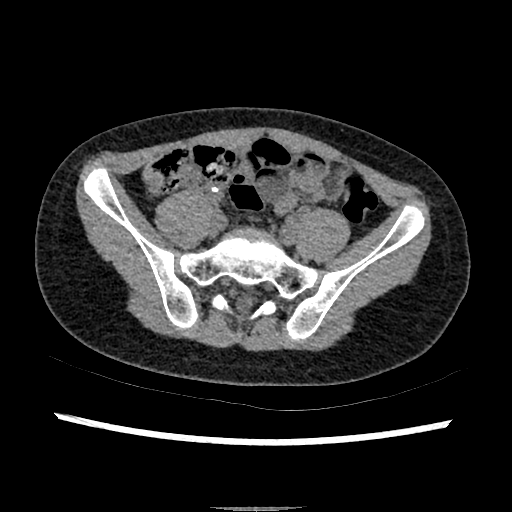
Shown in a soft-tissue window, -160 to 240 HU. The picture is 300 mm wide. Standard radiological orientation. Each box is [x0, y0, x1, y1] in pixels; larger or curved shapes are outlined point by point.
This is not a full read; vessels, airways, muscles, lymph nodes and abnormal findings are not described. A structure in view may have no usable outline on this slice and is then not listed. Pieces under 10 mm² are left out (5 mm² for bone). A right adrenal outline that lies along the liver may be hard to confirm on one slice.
CT, axial slice, 9 y, girl.
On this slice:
The large bowel is at outline 197,143 213,143 233,150 236,155 235,166 227,185 253,184 265,204 264,209 258,212 236,209 227,195 227,186 216,192 184,185 153,199 148,197 142,176 145,165 174,147; [341, 174, 379, 223]; area 21.0 cm². Small bowel at outline 261,136 268,136 293,152 308,150 346,161 351,170 341,179 338,197 335,200 314,202 299,200 287,213 278,215 253,182 233,181 240,162 239,147; area 19.1 cm². Bone: outline 99,168 107,172 114,193 128,221 150,243 173,254 173,272 190,291 197,313 195,321 189,327 176,325 169,318 150,263 131,232 97,205 85,191 84,182 91,172; outline 233,238 245,239 250,243 263,241 272,244 295,263 314,270 317,274 316,280 310,287 306,287 292,298 287,298 281,295 277,286 268,279 256,283 243,283 228,274 223,274 202,285 182,271 179,262 182,256 202,253; [213, 295, 227, 309]; [252, 301, 275, 317]; outline 406,206 413,206 421,212 424,219 421,229 408,241 360,270 334,300 313,332 304,338 293,338 288,332 287,323 296,308 304,300 317,293 326,274 345,269 369,255 383,241. Body surface (skin) at outline 233,106 297,110 349,124 419,158 444,182 465,225 470,257 469,280 450,323 424,353 399,367 349,383 225,385 162,375 127,365 89,348 57,321 38,285 34,243 40,204 60,164 82,143 110,128 162,114.